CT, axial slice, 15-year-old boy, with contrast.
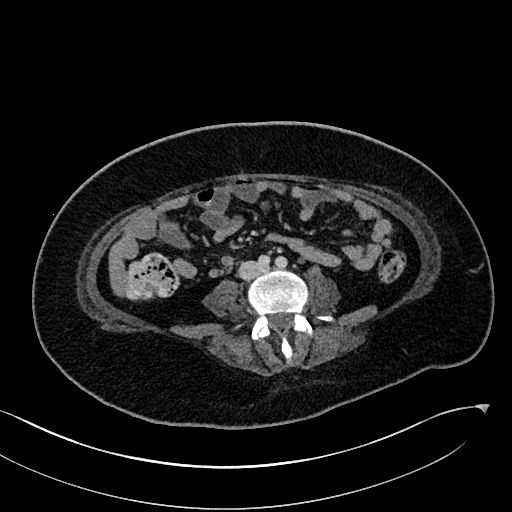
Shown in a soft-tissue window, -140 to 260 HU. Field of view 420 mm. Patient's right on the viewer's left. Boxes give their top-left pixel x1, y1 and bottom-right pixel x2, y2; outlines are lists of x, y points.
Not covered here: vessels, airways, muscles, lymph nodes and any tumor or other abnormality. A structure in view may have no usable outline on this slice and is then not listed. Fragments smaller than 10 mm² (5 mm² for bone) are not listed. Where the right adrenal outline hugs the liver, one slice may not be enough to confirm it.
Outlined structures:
- Liver: x1=109 y1=243 x2=126 y2=297
- Small bowel: outline [242, 178, 277, 180, 283, 182, 287, 189, 280, 193, 267, 188, 254, 203, 231, 195, 223, 213, 228, 217, 245, 214, 245, 223, 222, 242, 213, 240, 214, 230, 199, 220, 204, 209, 197, 207, 190, 199, 185, 205, 169, 209, 164, 214, 179, 224, 193, 244, 192, 248, 184, 251, 161, 239, 145, 240, 138, 237, 138, 254, 129, 260, 123, 258, 116, 240, 130, 220, 170, 199, 196, 190, 224, 186]; x1=172 y1=257 x2=197 y2=278; x1=208 y1=268 x2=220 y2=277; x1=220 y1=255 x2=232 y2=266; x1=259 y1=198 x2=270 y2=214; outline [271, 231, 277, 232, 284, 236, 304, 239, 329, 254, 339, 256, 342, 259, 342, 262, 337, 267, 331, 267, 315, 261, 305, 259, 300, 254, 283, 243, 270, 240, 265, 241, 265, 236, 267, 233]; outline [295, 184, 303, 187, 322, 185, 347, 192, 372, 204, 393, 226, 391, 247, 381, 249, 380, 255, 369, 270, 362, 271, 355, 268, 349, 263, 341, 246, 368, 243, 371, 240, 374, 221, 359, 218, 354, 205, 345, 200, 322, 201, 316, 206, 309, 219, 302, 220, 298, 215, 302, 206, 301, 201, 291, 195, 292, 186]; x1=340 y1=227 x2=357 y2=237
- Large bowel: x1=126 y1=252 x2=179 y2=300; x1=377 y1=249 x2=406 y2=282
- Bone: outline [277, 271, 291, 273, 303, 282, 307, 294, 305, 302, 298, 313, 305, 318, 311, 327, 311, 332, 309, 333, 306, 329, 301, 331, 294, 328, 294, 317, 297, 312, 270, 312, 263, 314, 267, 320, 266, 325, 269, 333, 254, 339, 252, 337, 252, 330, 261, 315, 250, 302, 250, 288, 259, 277]; x1=282 y1=338 x2=291 y2=357; x1=319 y1=316 x2=330 y2=319
- Body surface (skin): outline [278, 120, 325, 124, 369, 136, 413, 156, 451, 188, 479, 232, 493, 278, 493, 317, 481, 349, 460, 365, 422, 371, 314, 417, 252, 429, 153, 423, 111, 407, 73, 383, 44, 351, 32, 313, 32, 282, 38, 255, 64, 203, 99, 169, 149, 142, 203, 126]